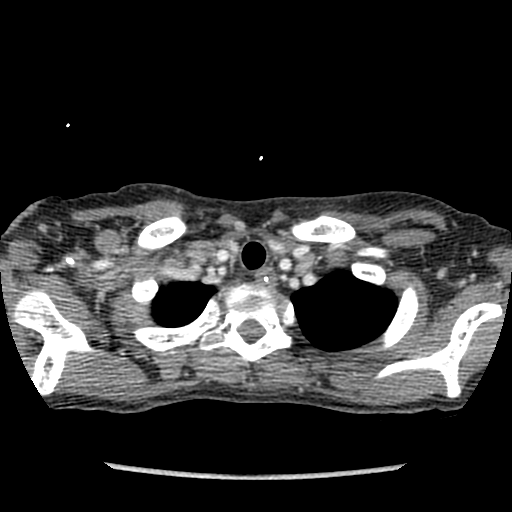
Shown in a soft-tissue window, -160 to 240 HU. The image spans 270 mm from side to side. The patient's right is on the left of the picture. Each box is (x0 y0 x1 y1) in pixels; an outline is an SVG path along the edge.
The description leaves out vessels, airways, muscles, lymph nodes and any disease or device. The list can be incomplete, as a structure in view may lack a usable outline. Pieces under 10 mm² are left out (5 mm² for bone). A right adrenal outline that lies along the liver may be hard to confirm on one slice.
Axial CT, 12-year-old male, contrast-enhanced.
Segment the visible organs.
| Structure | Location |
|---|---|
| Right lung | outline M178 282H198L205 286H210L214 291L209 296L201 312L194 319L182 325L169 327L159 323L154 316V299L161 288H167L171 284Z |
| Spinal canal | outline M247 320H254L261 325L262 334L259 339L249 340L244 338L240 334V325Z |
| Esophagus | (254 267 275 285) |
| Left lung | outline M338 271L389 291L395 297V310L386 327L372 339L348 349L329 351L317 347L304 334L292 296L300 289L313 286Z |
| Skeleton | outline M32 292L46 294L61 316L81 330L90 348L87 351L69 350L66 352L60 376L52 391L45 394L39 391L33 379L35 362L44 345L43 336L37 330L16 321L15 315L17 305Z; outline M149 279H152L157 284V290L150 299L145 302H139L133 297L132 289L136 282H143Z; outline M243 285L257 292L265 290L269 296L266 299L272 304L279 325L290 338L287 347L277 348L256 360H250L222 345L210 349L201 348L204 344L200 334L188 343L163 351L148 347L136 337L135 332L141 328L187 326L199 317L210 300L215 302L219 314L210 328L216 330L229 312L227 299L230 292Z with a hole M247 317H254L266 330L265 335L253 344H247L236 331Z; outline M168 217H176L183 223L185 229L180 236L173 241L156 248L143 247L138 243V238L145 227L158 220Z; (284 303 293 323); outline M321 216L332 217L349 224L354 230L353 237L346 241L340 242L338 245L325 241L302 240L294 235L293 228L295 226L304 222L315 220Z; outline M355 263L369 264L380 267L385 274L384 280L381 283H376L357 277L352 271V265Z; outline M481 303L497 304L502 311L497 317L483 321L473 332L467 348L458 362L457 383L459 393L457 395L452 397L448 395L445 378L438 369H406L378 376L390 364L428 357L442 350L450 342L452 329L457 319L467 309Z; outline M408 288H411L415 293L417 301V311L412 324L403 336L392 345L386 347L384 340L385 334L398 310L402 296Z |
| Outer skin contour | outline M138 183L166 184L206 196L234 200L339 196L376 191L411 192L435 198L509 230L510 301L491 355L473 390L454 409L412 414L359 415L291 403L218 400L183 401L132 414L53 407L37 389L22 360L1 301V231L38 200L76 197Z |